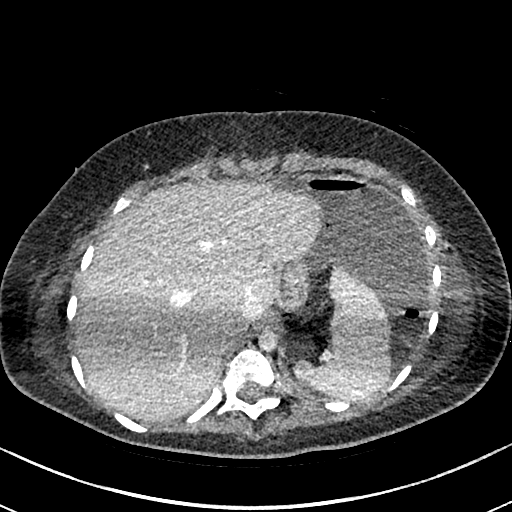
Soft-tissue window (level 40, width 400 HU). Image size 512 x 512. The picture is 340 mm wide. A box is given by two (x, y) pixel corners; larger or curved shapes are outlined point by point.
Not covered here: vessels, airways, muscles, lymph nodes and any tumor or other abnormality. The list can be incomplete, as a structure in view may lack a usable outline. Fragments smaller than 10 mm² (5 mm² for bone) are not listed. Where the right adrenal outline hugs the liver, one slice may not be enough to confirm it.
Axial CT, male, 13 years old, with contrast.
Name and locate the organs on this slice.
The spinal canal is at (242, 385)-(259, 400). The liver is at outline (206, 179) (256, 182) (308, 198) (319, 210) (319, 229) (308, 246) (277, 267) (270, 304) (259, 299) (243, 302) (241, 314) (247, 329) (224, 360) (215, 383) (205, 397) (180, 417) (160, 422) (141, 421) (109, 404) (84, 372) (76, 333) (80, 291) (106, 230) (127, 207) (156, 188); 171.2 cm². Spleen at outline (335, 269) (344, 270) (376, 293) (389, 329) (387, 381) (375, 393) (356, 402) (339, 399) (311, 386) (293, 369) (298, 360) (318, 367) (334, 358) (334, 304) (329, 279); 32.5 cm². Stomach at (275, 259)-(307, 312); 6.4 cm². Bones: (67, 296)-(76, 319); (72, 356)-(85, 387); (81, 246)-(93, 270); (114, 198)-(130, 213); outline (117, 413) (121, 414) (145, 428) (145, 431) (139, 432) (127, 428) (117, 420) (115, 417); outline (216, 386) (221, 393) (221, 399) (198, 420) (194, 422) (189, 422) (187, 420) (188, 418) (209, 399) (213, 389); outline (250, 349) (258, 352) (267, 360) (274, 378) (268, 385) (262, 385) (248, 378) (236, 391) (235, 396) (251, 405) (263, 398) (277, 398) (279, 402) (275, 407) (267, 408) (262, 411) (254, 419) (241, 409) (229, 409) (218, 413) (227, 399) (223, 381) (230, 370) (229, 364) (241, 352); (326, 401)-(348, 412); (389, 366)-(410, 389); (402, 188)-(415, 205); (425, 226)-(436, 245); (428, 312)-(437, 333); (432, 266)-(441, 286). Skin surface at outline (274, 110) (345, 114) (392, 128) (435, 159) (474, 203) (497, 243) (511, 285) (510, 340) (478, 392) (443, 415) (370, 443) (267, 461) (201, 457) (128, 445) (97, 433) (22, 393) (1, 368) (1, 273) (27, 227) (74, 171) (110, 141) (152, 122) (204, 112).